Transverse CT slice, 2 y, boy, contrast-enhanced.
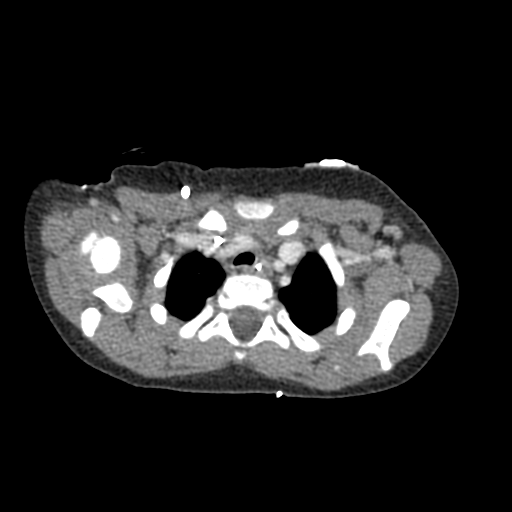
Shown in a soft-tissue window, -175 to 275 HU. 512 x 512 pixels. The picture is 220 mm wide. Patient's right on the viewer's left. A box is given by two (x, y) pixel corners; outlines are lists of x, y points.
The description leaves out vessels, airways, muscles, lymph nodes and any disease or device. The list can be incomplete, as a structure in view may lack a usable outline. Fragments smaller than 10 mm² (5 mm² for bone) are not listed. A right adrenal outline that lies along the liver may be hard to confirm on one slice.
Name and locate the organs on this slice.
Right lung: outline (195, 252) (207, 260) (215, 261) (223, 271) (223, 278) (215, 290) (204, 299) (199, 310) (188, 319) (183, 319) (175, 315) (166, 305) (168, 284) (177, 264) (185, 256); area 4.7 cm²
Vertebral canal: outline (239, 305) (254, 306) (261, 315) (261, 325) (256, 334) (250, 339) (238, 338) (232, 332) (230, 327) (230, 311) (234, 307)
Esophagus: (243, 255)-(272, 277)
Left lung: outline (314, 254) (325, 265) (335, 287) (335, 314) (330, 323) (309, 333) (292, 320) (290, 312) (280, 298) (280, 292) (292, 283) (300, 263) (308, 255); area 5.5 cm²
Bone: outline (92, 232) (95, 233) (99, 238) (105, 236) (113, 238) (119, 246) (120, 254) (118, 263) (115, 268) (107, 273) (98, 273) (92, 265) (90, 260) (90, 253) (83, 253) (81, 250) (82, 242); (81, 307)-(100, 336); outline (116, 282) (124, 287) (132, 301) (131, 307) (124, 312) (112, 309) (100, 297) (93, 293) (93, 291) (96, 288); (150, 303)-(166, 324); (154, 258)-(172, 287); (179, 305)-(213, 338); (198, 210)-(224, 230); outline (221, 312) (227, 316) (227, 322) (233, 336) (239, 343) (238, 345) (231, 343) (221, 335) (213, 335) (204, 341) (202, 341) (198, 337) (198, 332); outline (241, 275) (257, 276) (267, 280) (270, 283) (272, 291) (270, 298) (273, 303) (269, 309) (262, 310) (247, 304) (237, 305) (230, 309) (220, 306) (218, 298) (223, 292) (226, 281); (236, 203)-(273, 218); outline (268, 315) (271, 316) (276, 327) (287, 337) (289, 345) (286, 348) (284, 348) (272, 340) (263, 340) (252, 346) (243, 345) (247, 344) (255, 337) (262, 326) (265, 318); outline (282, 309) (287, 314) (289, 320) (299, 330) (313, 338) (318, 343) (318, 349) (313, 351) (304, 351) (294, 343) (288, 331) (277, 320) (277, 314); (278, 220)-(298, 236); (319, 243)-(344, 285); (336, 307)-(355, 334); outline (393, 300) (402, 300) (407, 302) (409, 305) (409, 310) (400, 321) (393, 339) (388, 347) (388, 358) (391, 366) (384, 370) (381, 367) (380, 360) (374, 353) (364, 353) (359, 355) (358, 352) (370, 337) (382, 310) (389, 302)
Body surface (skin): outline (164, 161) (186, 162) (203, 170) (218, 166) (295, 165) (304, 170) (359, 167) (380, 179) (422, 219) (445, 251) (455, 272) (457, 304) (451, 324) (436, 351) (413, 376) (396, 386) (339, 398) (198, 393) (141, 387) (86, 363) (58, 334) (35, 292) (24, 245) (26, 207) (34, 191) (46, 182) (63, 180) (80, 186) (96, 185) (106, 183) (112, 172) (123, 166) (140, 163) (151, 167)